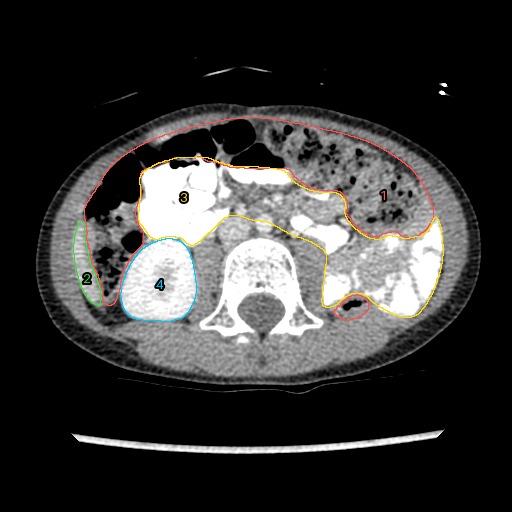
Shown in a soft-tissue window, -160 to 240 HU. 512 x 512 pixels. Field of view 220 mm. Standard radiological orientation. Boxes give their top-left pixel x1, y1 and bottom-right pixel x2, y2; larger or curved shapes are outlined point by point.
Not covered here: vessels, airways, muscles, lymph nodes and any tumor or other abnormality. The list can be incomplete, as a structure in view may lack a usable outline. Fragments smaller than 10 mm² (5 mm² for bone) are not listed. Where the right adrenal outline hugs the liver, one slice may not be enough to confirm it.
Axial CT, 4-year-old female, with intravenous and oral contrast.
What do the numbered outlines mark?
1: large intestine
2: liver
3: small intestine
4: right kidney
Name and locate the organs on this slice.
- Liver: outline [79, 222, 84, 223, 84, 237, 89, 261, 99, 285, 100, 303, 98, 305, 92, 303, 86, 297, 81, 288, 76, 272, 73, 254, 73, 243, 74, 234]
- Small intestine: outline [176, 157, 208, 157, 233, 166, 284, 170, 305, 188, 340, 194, 345, 201, 347, 219, 370, 238, 419, 236, 436, 217, 441, 227, 443, 255, 431, 296, 421, 311, 411, 317, 392, 314, 361, 293, 352, 293, 337, 304, 325, 307, 321, 302, 326, 263, 324, 251, 266, 221, 239, 215, 225, 217, 194, 245, 174, 236, 150, 237, 138, 220, 139, 177, 152, 165]
- Large intestine: outline [242, 117, 272, 118, 314, 126, 348, 134, 383, 148, 409, 166, 424, 185, 433, 208, 431, 223, 412, 238, 395, 231, 372, 236, 359, 229, 347, 216, 347, 201, 339, 191, 314, 189, 294, 177, 288, 169, 229, 167, 200, 156, 175, 157, 140, 174, 141, 196, 135, 215, 143, 231, 143, 244, 122, 273, 115, 302, 105, 304, 90, 258, 84, 219, 86, 202, 105, 172, 121, 156, 153, 138, 191, 126]; outline [356, 294, 363, 296, 368, 302, 368, 309, 365, 313, 359, 317, 345, 320, 340, 318, 333, 312, 336, 307, 348, 296]
- Right kidney: outline [165, 238, 181, 241, 190, 253, 196, 281, 194, 301, 183, 317, 171, 321, 133, 318, 122, 306, 122, 281, 137, 253, 148, 244]
- Skeleton: outline [258, 238, 272, 240, 287, 249, 294, 262, 301, 301, 307, 311, 322, 321, 319, 327, 307, 328, 300, 335, 270, 333, 284, 316, 285, 307, 278, 297, 266, 291, 248, 293, 237, 306, 239, 317, 253, 331, 223, 335, 216, 329, 200, 327, 200, 322, 213, 313, 219, 304, 226, 258, 236, 246]
- Outer skin contour: outline [201, 104, 326, 108, 385, 126, 433, 154, 462, 186, 479, 228, 479, 270, 473, 290, 458, 315, 433, 339, 398, 361, 358, 375, 307, 385, 212, 385, 155, 377, 111, 365, 72, 342, 50, 318, 36, 277, 37, 242, 50, 202, 72, 171, 104, 145, 160, 116]